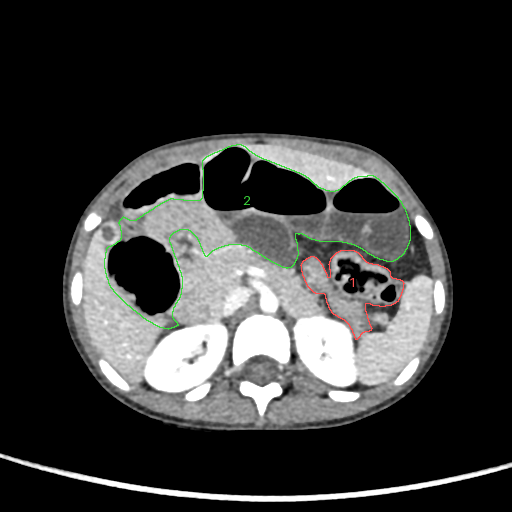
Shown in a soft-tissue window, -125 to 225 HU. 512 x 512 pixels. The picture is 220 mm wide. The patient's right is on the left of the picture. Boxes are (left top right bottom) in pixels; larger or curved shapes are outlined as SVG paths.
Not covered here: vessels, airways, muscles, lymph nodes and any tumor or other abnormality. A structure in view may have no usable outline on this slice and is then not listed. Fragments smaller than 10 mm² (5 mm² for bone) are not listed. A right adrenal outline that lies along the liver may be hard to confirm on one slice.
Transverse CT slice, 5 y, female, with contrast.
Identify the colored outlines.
1: large intestine
2: small intestine
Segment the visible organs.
- Liver: outline M92 234L103 246L102 268L112 293L140 318L160 331L141 365L140 383L130 382L118 372L98 345L88 325L84 270Z; outline M247 144L271 145L309 152L354 166L367 173L354 175L339 187L328 189L317 184L309 176L300 171L259 155L250 149Z
- Gallbladder: (98 222 119 244)
- Small intestine: outline M236 144L299 172L330 191L339 189L354 177L375 176L405 208L410 240L404 253L393 261H386L350 243L319 241L296 233L298 255L294 264L286 268L240 244L219 247L205 256L197 238L189 230L180 229L169 238L182 276L181 294L172 312L178 325L168 329L146 320L113 291L106 277L105 252L121 237L119 220L123 216L135 220L170 198L199 200L203 189L202 160Z
- Duodenum: outline M187 160H197L200 163L201 194L198 198L167 197L135 218L128 217L121 212L119 208L120 199L133 185L158 170Z; outline M180 231L189 232L195 238L206 275L224 292L223 312L218 321L210 320L183 324L174 316V311L182 296L184 277L171 238Z
- Right kidney: outline M211 322L225 326L228 342L219 365L205 380L176 392L160 391L145 380L143 370L146 360L165 336L182 328Z
- Pancreas: outline M227 246L247 248L260 262L291 276L314 298L325 313L308 316L291 315L269 285L264 271L257 265H248L242 272L240 283L234 287H224L217 283L208 274L206 264L212 253Z; (371 312 389 327)
- Spinal canal: (242 354 279 385)
- Left kidney: outline M310 317L331 318L349 329L354 351L357 378L355 382L344 387L329 384L314 375L301 360L295 347L294 326L297 320Z
- Large intestine: outline M340 250L358 252L367 262L387 268L393 278L404 283L401 295L395 303L385 306L365 304L372 328L357 339L349 325L331 312L325 295L315 293L307 286L301 271L302 261L314 256L329 277L330 258Z
- Spleen: outline M420 274L431 279L433 290L431 320L421 348L390 380L377 385L363 384L358 376L356 361L361 338L366 334L387 329L400 308L406 286Z
- Bones: (71 273 82 304); (84 213 100 230); (99 360 129 390); (186 383 209 401); (233 315 289 365); outline M244 381L251 382L260 387L275 382L280 386L281 393L279 395L272 397L269 400L261 415L258 411L255 400L251 396L244 395L240 391V384Z; (329 391 358 402); (394 358 418 385); (415 216 432 238); (434 281 444 313)
- Skin surface: outline M252 133L344 140L374 151L399 173L419 198L443 240L451 269L453 297L450 323L441 349L422 379L405 396L363 419L325 429L247 433L195 431L165 425L141 415L112 396L90 372L71 338L63 307L64 266L76 225L98 192L133 160L160 146L203 136Z